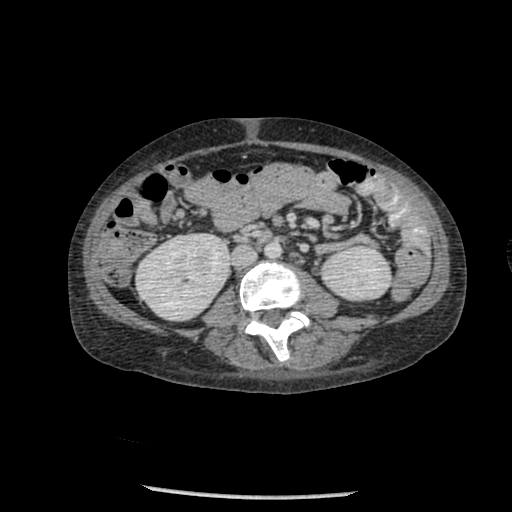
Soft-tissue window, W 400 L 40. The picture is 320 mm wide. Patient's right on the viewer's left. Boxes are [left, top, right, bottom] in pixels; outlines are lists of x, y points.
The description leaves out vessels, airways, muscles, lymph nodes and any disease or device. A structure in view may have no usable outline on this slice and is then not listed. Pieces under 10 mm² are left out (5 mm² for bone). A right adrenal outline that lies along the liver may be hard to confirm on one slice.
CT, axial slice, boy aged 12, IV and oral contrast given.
Structures:
| Structure | Location |
|---|---|
| Large bowel | outline 125,196 129,196 133,200 140,228 155,233 159,238 135,258 129,284 115,287 109,284 101,274 99,236 101,228 110,219 121,199; outline 171,162 185,165 194,179 205,177 216,169 253,169 273,162 288,162 316,169 317,180 309,196 286,202 269,214 262,212 242,191 212,215 203,206 190,201 183,187 174,185 156,169; [394, 249, 431, 299]; area 38.5 cm² |
| Small bowel | [124, 169, 177, 226]; outline 243,195 245,195 251,201 259,215 249,223 234,231 225,233 217,230 214,227 212,219 221,213 231,203; outline 332,156 364,162 400,184 415,201 427,223 431,240 429,252 406,247 401,241 400,232 390,228 388,215 371,197 345,190 343,192 350,196 352,207 343,216 294,207 316,193 320,174 326,161; outline 362,231 367,232 377,242 380,248 365,243 355,243 329,253 316,254 314,251 314,246 317,243 336,242 349,238; area 35.2 cm² |
| Right kidney | outline 193,233 211,234 223,241 229,258 227,276 212,299 194,317 186,321 170,321 157,315 140,296 136,288 136,271 155,248 172,238; area 24.3 cm² |
| Left kidney | outline 354,246 376,250 389,266 391,273 389,284 378,297 363,300 347,299 335,293 322,279 322,268 326,260 330,256; area 11.6 cm² |
| Bone | [240, 262, 299, 311]; outline 295,311 302,313 308,319 309,322 307,325 303,325 296,330 292,331 288,335 286,340 288,357 286,359 280,360 267,340 261,334 250,334 245,330 252,321 256,321 276,330 282,322 284,320 289,319 292,316 291,313 |
| Body surface (skin) | outline 272,116 314,120 362,136 396,156 434,190 457,226 465,255 465,299 454,330 435,349 399,371 360,383 291,394 183,385 118,369 93,357 81,345 72,327 68,301 68,254 76,224 96,190 133,153 172,130 213,118; [508, 246, 510, 261] |